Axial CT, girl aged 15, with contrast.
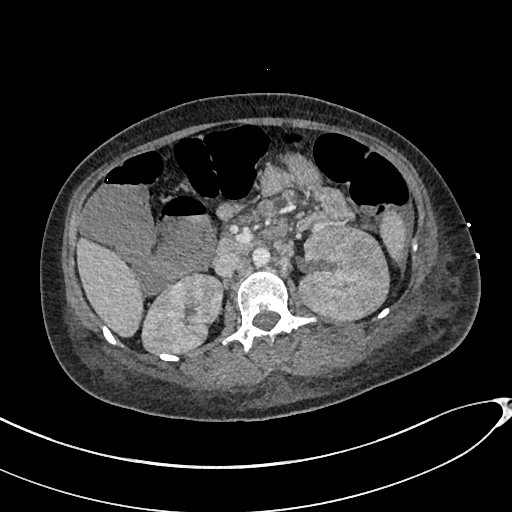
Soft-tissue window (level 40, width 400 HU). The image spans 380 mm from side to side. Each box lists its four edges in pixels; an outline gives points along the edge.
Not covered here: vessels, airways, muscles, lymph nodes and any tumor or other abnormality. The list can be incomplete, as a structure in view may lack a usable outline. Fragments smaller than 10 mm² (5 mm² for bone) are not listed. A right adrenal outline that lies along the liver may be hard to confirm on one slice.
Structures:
- Liver: outline (80, 237) (87, 238) (113, 252) (130, 268) (137, 281) (142, 297) (142, 313) (137, 328) (129, 337) (119, 336) (100, 317) (87, 297) (77, 261) (77, 243)
- Large intestine: outline (236, 123) (262, 126) (271, 141) (270, 150) (259, 166) (253, 192) (239, 201) (216, 198) (209, 203) (216, 240) (206, 270) (184, 273) (153, 297) (144, 297) (132, 267) (114, 250) (78, 231) (82, 207) (101, 184) (103, 176) (126, 157) (149, 149) (164, 153) (175, 140); left=278, top=129, right=306, bottom=147; outline (322, 131) (352, 136) (389, 158) (407, 181) (413, 197) (411, 203) (401, 210) (388, 207) (377, 221) (359, 214) (348, 200) (347, 186) (328, 181) (311, 159) (312, 141)
- Right kidney: outline (196, 273) (214, 277) (223, 289) (219, 313) (208, 326) (203, 342) (184, 353) (157, 355) (150, 352) (142, 343) (141, 332) (151, 304) (159, 294) (179, 279)
- Small intestine: left=215, top=202, right=242, bottom=222; outline (285, 151) (298, 152) (307, 157) (324, 185) (342, 192) (356, 218) (318, 220) (312, 222) (308, 229) (298, 231) (294, 226) (297, 219) (319, 208) (320, 203) (297, 189) (288, 196) (275, 194) (271, 197) (276, 209) (274, 215) (249, 223) (238, 223) (236, 220) (247, 213) (261, 197) (259, 182) (264, 166) (270, 162) (288, 171) (276, 158) (278, 154); outline (280, 216) (285, 216) (288, 219) (289, 230) (286, 233) (273, 239) (262, 238) (259, 234) (270, 226)
- Duodenum: left=216, top=237, right=265, bottom=254
- Spinal canal: left=254, top=310, right=277, bottom=330
- Left kidney: outline (329, 224) (350, 226) (371, 236) (379, 245) (387, 265) (389, 288) (385, 299) (370, 313) (356, 320) (321, 315) (307, 307) (297, 293) (298, 281) (303, 275) (315, 270) (334, 272) (337, 269) (328, 260) (307, 261) (304, 258) (304, 243) (313, 232)
- Spleen: left=379, top=209, right=406, bottom=263
- Bones: left=103, top=327, right=115, bottom=343; left=160, top=354, right=177, bottom=360; outline (257, 272) (269, 272) (282, 281) (287, 294) (287, 309) (293, 316) (313, 318) (313, 320) (292, 328) (289, 332) (280, 331) (271, 335) (266, 333) (254, 336) (250, 347) (246, 350) (238, 339) (222, 342) (234, 334) (241, 326) (242, 316) (237, 299) (238, 290) (249, 276) with a hole (264, 309) (276, 311) (281, 316) (269, 332) (252, 325) (255, 314); left=378, top=309, right=388, bottom=317
- Skin surface: outline (259, 92) (298, 94) (343, 106) (397, 132) (427, 158) (453, 195) (477, 254) (479, 303) (467, 334) (445, 356) (403, 377) (321, 409) (263, 421) (174, 419) (126, 409) (91, 395) (70, 378) (56, 358) (42, 312) (42, 242) (60, 190) (91, 152) (122, 130) (153, 114) (202, 98)